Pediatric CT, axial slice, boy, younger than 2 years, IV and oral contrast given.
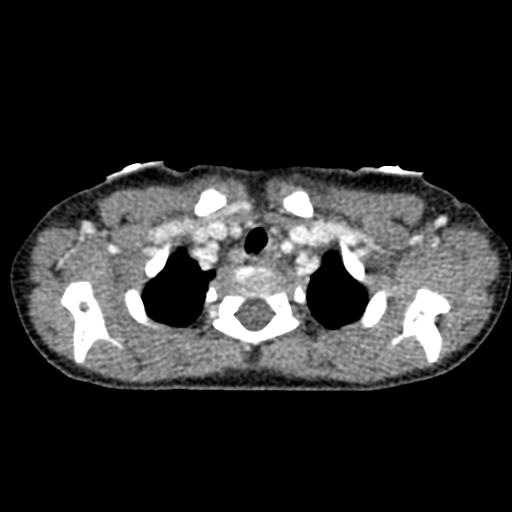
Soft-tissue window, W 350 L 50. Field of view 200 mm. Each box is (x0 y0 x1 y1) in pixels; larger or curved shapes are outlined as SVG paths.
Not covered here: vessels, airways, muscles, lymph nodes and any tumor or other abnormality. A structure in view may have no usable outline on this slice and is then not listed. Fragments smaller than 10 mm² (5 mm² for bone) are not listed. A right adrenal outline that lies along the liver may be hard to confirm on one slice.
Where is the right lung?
Outline M179 251H183L203 272H211L213 275L207 282L201 308L195 318L185 325H172L150 316L142 297L147 285L164 269L171 256Z.
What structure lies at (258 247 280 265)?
Esophagus.
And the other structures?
Vertebral canal: (235 298 275 331)
Left lung: outline M329 253L335 254L345 271L362 288L366 296L365 305L359 316L352 321L335 327H328L322 323L313 314L308 303V286L312 276L323 264L325 256Z
Bone: outline M77 282L89 283L92 295L101 312L108 337L118 344H115L109 339L98 338L93 341L85 353L83 360L80 362L76 360L74 354L73 333L75 320L72 313L61 303L66 289L72 283Z; (125 290 146 323); (145 246 168 276); (195 189 225 216); outline M279 293L285 294L291 310V316L298 322V324L289 331L253 342L244 341L231 336L219 330L213 324L214 320L219 317V306L224 298L226 296H239L243 298V300L233 313V316L248 331L257 332L263 329L276 314L262 294L265 296H272Z; (237 268 253 279); (283 191 312 215); (342 246 364 279); (362 291 385 326); outline M423 288L440 295L446 300L449 306L446 312L436 314L433 319V324L441 338L438 356L434 361L428 360L424 347L414 335L402 337L396 343H392L395 338L404 332L403 324L406 316L405 314L415 299L417 291Z
Body surface (skin): outline M142 162L175 166L211 163L242 167L391 166L410 170L469 204L510 242V302L484 341L460 364L435 377L388 389L146 391L107 388L74 379L49 363L26 334L12 296V264L28 234L56 204L122 168Z